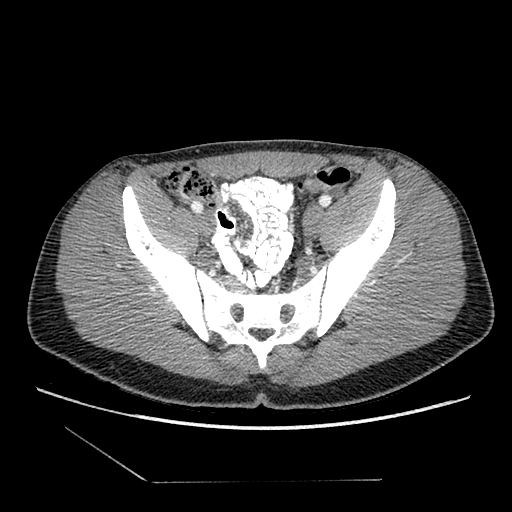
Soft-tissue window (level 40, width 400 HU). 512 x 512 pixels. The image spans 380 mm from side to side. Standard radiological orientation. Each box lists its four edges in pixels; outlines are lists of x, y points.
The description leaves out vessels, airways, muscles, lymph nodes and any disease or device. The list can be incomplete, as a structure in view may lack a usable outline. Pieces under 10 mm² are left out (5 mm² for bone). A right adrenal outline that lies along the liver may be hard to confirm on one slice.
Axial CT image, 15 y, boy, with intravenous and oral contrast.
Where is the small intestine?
Outline (251, 176) (268, 177) (283, 184) (289, 182) (293, 188) (292, 252) (275, 277) (261, 287) (247, 287) (236, 280) (223, 266) (211, 238) (214, 212) (222, 200) (220, 183).
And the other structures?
Large intestine: left=158, top=164, right=221, bottom=208; left=296, top=165, right=354, bottom=195
Bones: outline (386, 179) (393, 184) (396, 194) (394, 231) (388, 247) (322, 335) (319, 336) (317, 327) (313, 326) (291, 343) (274, 345) (266, 354) (263, 367) (245, 343) (228, 343) (212, 329) (207, 330) (208, 339) (202, 339) (151, 272) (135, 257) (125, 235) (122, 194) (130, 186) (150, 233) (166, 249) (183, 256) (196, 272) (203, 271) (211, 285) (233, 294) (289, 294) (311, 282) (324, 266) (328, 267) (340, 248) (354, 242) (365, 231) (375, 213) with a hole (233, 302) (244, 308) (243, 320) (239, 323) (230, 314) (229, 307) with a hole (285, 303) (295, 306) (294, 315) (286, 324) (279, 319) (280, 308) with a hole (251, 326) (272, 327) (275, 333) (259, 342) (247, 332)
Skin surface: outline (236, 140) (314, 140) (384, 148) (399, 152) (429, 170) (454, 194) (471, 225) (493, 299) (493, 321) (486, 335) (452, 361) (397, 393) (353, 407) (321, 410) (168, 405) (118, 389) (41, 349) (28, 328) (30, 287) (46, 235) (69, 198) (97, 171) (123, 156)